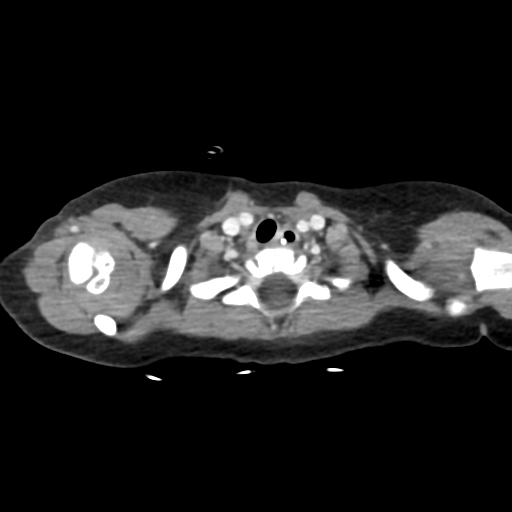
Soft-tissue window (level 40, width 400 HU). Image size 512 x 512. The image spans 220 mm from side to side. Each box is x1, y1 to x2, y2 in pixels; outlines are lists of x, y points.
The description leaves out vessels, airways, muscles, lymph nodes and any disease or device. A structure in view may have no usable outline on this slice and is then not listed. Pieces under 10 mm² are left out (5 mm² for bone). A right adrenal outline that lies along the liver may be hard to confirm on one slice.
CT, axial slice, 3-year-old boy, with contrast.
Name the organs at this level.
Spinal canal and esophagus.
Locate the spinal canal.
Outline [273, 273, 282, 273, 286, 275, 295, 285, 295, 295, 292, 301, 285, 307, 279, 309, 269, 309, 265, 307, 260, 302, 257, 293, 261, 279].
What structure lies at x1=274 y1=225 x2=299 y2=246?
Esophagus.
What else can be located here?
- Skeleton: outline [81, 242, 90, 246, 96, 254, 107, 252, 113, 260, 113, 268, 109, 273, 108, 284, 99, 293, 92, 293, 86, 287, 88, 283, 99, 273, 95, 266, 93, 265, 91, 267, 91, 275, 81, 283, 75, 283, 70, 278, 68, 265, 69, 257, 74, 247]; x1=94 y1=315 x2=115 y2=334; outline [180, 246, 185, 250, 186, 253, 185, 264, 182, 272, 174, 284, 167, 289, 163, 289, 162, 285, 166, 277, 171, 256, 175, 249]; outline [227, 276, 236, 278, 237, 281, 229, 287, 222, 289, 212, 297, 196, 297, 191, 291, 191, 287, 193, 285, 206, 282, 215, 278, 223, 278]; x1=223 y1=285 x2=259 y2=307; outline [267, 248, 289, 249, 293, 252, 293, 261, 295, 262, 300, 256, 304, 256, 305, 265, 302, 270, 295, 275, 295, 277, 283, 271, 273, 271, 260, 278, 255, 278, 247, 268, 246, 263, 250, 260, 257, 266, 258, 261, 255, 257, 256, 255]; x1=296 y1=281 x2=329 y2=304; x1=333 y1=278 x2=348 y2=287; outline [389, 262, 392, 262, 407, 276, 419, 282, 425, 288, 427, 288, 429, 290, 429, 295, 426, 298, 419, 300, 410, 297, 401, 291, 391, 280, 388, 274, 387, 266]; x1=451 y1=301 x2=463 y2=313; outline [477, 248, 510, 254, 510, 287, 486, 288, 481, 290, 477, 289, 476, 280, 471, 269, 474, 253]
- Outer skin contour: outline [178, 169, 211, 171, 262, 181, 301, 180, 339, 186, 433, 180, 469, 188, 510, 209, 510, 349, 487, 343, 460, 347, 398, 343, 295, 364, 253, 365, 220, 359, 175, 358, 143, 367, 122, 368, 52, 350, 35, 341, 1, 312, 1, 256, 25, 241, 67, 203, 99, 185, 141, 172]